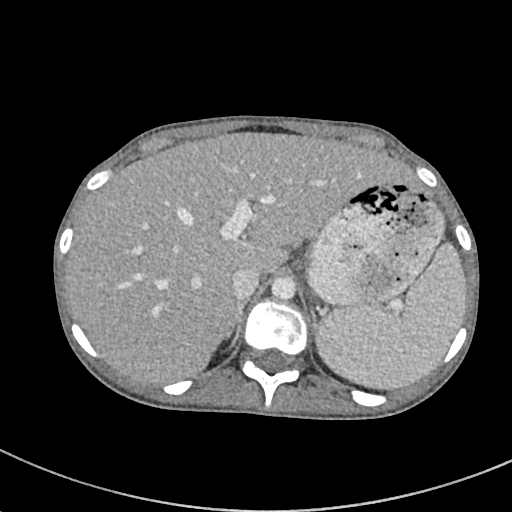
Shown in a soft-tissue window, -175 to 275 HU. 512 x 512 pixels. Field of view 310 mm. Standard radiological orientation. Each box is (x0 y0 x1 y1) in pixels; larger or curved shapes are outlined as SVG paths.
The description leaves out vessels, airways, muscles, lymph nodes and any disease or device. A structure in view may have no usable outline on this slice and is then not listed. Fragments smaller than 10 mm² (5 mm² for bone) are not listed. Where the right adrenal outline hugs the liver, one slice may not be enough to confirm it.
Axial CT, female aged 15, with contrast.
On this slice:
- Spinal canal: outline M269 350L277 352L285 360L284 367L277 372H267L261 364L262 356Z
- Liver: outline M244 133L328 139L365 148L405 164L434 194L410 183L391 180L368 183L353 190L328 211L305 241L278 266L266 273L242 266L234 271L231 285L235 302L231 319L199 372L165 382L142 381L125 375L96 350L70 308L63 260L74 240L76 210L89 193L104 186L115 174L141 158L192 140Z; 175.5 cm²
- Spleen: outline M446 242L453 245L461 263L465 299L459 328L438 365L421 379L391 389L360 385L331 369L318 352L315 341L324 316L339 308L375 305L383 306L396 315L401 314L408 291Z; 44.7 cm²
- Stomach: outline M379 182L407 184L426 193L443 214L444 236L421 273L395 297L383 302L346 306L326 303L314 294L306 281L303 269L306 247L333 208L355 191Z; 47.9 cm²
- Right adrenal gland: outline M245 299L246 304L242 311L238 339L229 351L221 354V351L231 344L233 338L236 335V322L231 335L229 338H226V334L233 323L235 310Z; 1.5 cm²
- Left adrenal gland: (309 307 316 333)
- Bones: (59 229 72 253); outline M74 324L77 325L83 332L96 355L93 356L87 352L74 337L72 331V326Z; (87 171 108 189); (164 381 191 394); outline M247 361H250L255 367L264 371L269 376H273L280 372L293 370H296L298 372V376L292 381L280 383L275 388L272 394L271 401L268 405H266V396L262 385L257 380L248 376L243 370L244 364Z; outline M266 301L283 304L300 314L305 324L306 334L305 345L301 350L290 354L277 347L259 349L247 342L245 338L247 319L256 305Z; outline M355 390L367 394L382 396L385 400L382 403L374 406L362 405L353 398L352 392Z; (418 168 436 186); outline M462 328L465 330L466 333L463 343L456 353L447 361H445V357L456 334Z; (456 225 470 249)
- Skin surface: outline M238 115L292 116L376 126L429 163L449 188L467 220L477 249V316L471 342L460 364L435 392L421 402L399 413L371 419H305L165 409L139 403L112 390L96 378L73 351L58 312L53 253L60 223L83 179L129 141L152 128L188 120Z